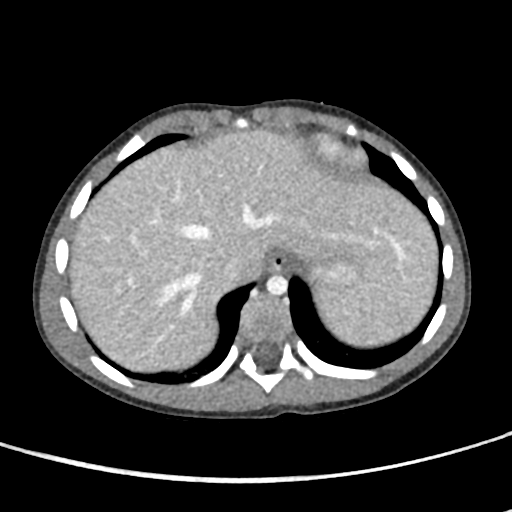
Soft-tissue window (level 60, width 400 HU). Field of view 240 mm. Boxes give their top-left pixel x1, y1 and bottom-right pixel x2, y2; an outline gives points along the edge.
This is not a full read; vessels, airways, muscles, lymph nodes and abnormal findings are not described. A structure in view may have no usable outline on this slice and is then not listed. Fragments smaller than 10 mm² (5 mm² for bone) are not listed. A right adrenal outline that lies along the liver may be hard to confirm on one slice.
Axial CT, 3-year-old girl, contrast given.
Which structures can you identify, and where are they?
The liver is at outline [256, 131, 297, 138, 315, 162, 332, 172, 378, 178, 406, 199, 432, 232, 392, 233, 383, 238, 364, 260, 301, 257, 284, 245, 269, 244, 261, 255, 260, 275, 230, 287, 217, 298, 214, 308, 216, 337, 203, 356, 183, 367, 153, 371, 138, 371, 120, 364, 87, 332, 72, 290, 72, 245, 87, 208, 114, 177, 153, 152, 167, 148, 196, 148, 216, 136]; area 104.2 cm². Right lung: outline [167, 134, 180, 135, 181, 138, 176, 139, 165, 145, 161, 145, 127, 162, 132, 155, 135, 154, 149, 142, 159, 136]; outline [245, 287, 248, 289, 247, 297, 239, 310, 237, 329, 231, 345, 219, 364, 209, 369, 202, 364, 216, 348, 220, 337, 221, 327, 218, 316, 218, 305, 226, 295]; area 4.2 cm². Esophagus: x1=268 y1=252 x2=286 y2=273. Left lung at outline [295, 277, 300, 278, 309, 288, 324, 326, 338, 340, 355, 348, 374, 348, 396, 341, 421, 322, 438, 291, 438, 302, 421, 337, 404, 354, 378, 367, 344, 367, 317, 357, 296, 333, 290, 315, 288, 297, 288, 285]; outline [364, 144, 375, 148, 392, 159, 400, 171, 411, 181, 425, 200, 428, 215, 422, 212, 399, 191, 372, 173]; area 12.4 cm². The heart is at outline [323, 129, 342, 136, 353, 144, 359, 146, 364, 151, 367, 158, 365, 169, 357, 173, 347, 173, 331, 169, 318, 162, 308, 152, 306, 142, 313, 133]; area 4.1 cm². Stomach: outline [312, 260, 362, 261, 363, 264, 361, 266, 360, 276, 357, 281, 350, 287, 345, 287, 329, 283, 320, 279, 308, 277, 306, 274, 306, 269]; area 2.7 cm². Spleen at outline [401, 232, 428, 233, 435, 241, 437, 277, 427, 310, 413, 328, 388, 343, 371, 347, 344, 343, 322, 320, 311, 282, 320, 281, 346, 289, 353, 287, 374, 248, 387, 237]; area 20.8 cm². Bone: x1=55 y1=239 x2=68 y2=272; x1=60 y1=297 x2=76 y2=330; x1=70 y1=182 x2=91 y2=218; outline [92, 356, 99, 358, 117, 370, 132, 385, 129, 386, 121, 384, 102, 373, 92, 362]; x1=117 y1=135 x2=144 y2=160; outline [232, 346, 236, 347, 237, 355, 230, 366, 218, 379, 204, 385, 191, 385, 215, 370, 225, 360]; outline [248, 353, 251, 356, 256, 367, 255, 371, 258, 374, 283, 374, 282, 377, 269, 391, 267, 392, 259, 383, 240, 367, 241, 362]; outline [286, 344, 289, 346, 292, 357, 298, 364, 302, 368, 308, 369, 311, 372, 312, 376, 310, 379, 308, 379, 301, 371, 294, 367, 285, 370, 280, 367, 280, 362, 283, 357, 283, 351]; outline [299, 341, 301, 341, 314, 356, 327, 364, 344, 368, 366, 370, 375, 373, 371, 377, 364, 379, 338, 378, 320, 374, 310, 367, 298, 352, 297, 343]; x1=391 y1=152 x2=416 y2=179; x1=422 y1=305 x2=445 y2=343; x1=428 y1=196 x2=444 y2=224; x1=442 y1=245 x2=452 y2=278. Body surface (skin): outline [283, 99, 331, 104, 365, 118, 405, 147, 443, 189, 463, 231, 471, 275, 467, 318, 451, 348, 419, 378, 371, 406, 336, 415, 286, 415, 258, 422, 188, 421, 153, 415, 118, 401, 68, 370, 50, 352, 40, 335, 33, 311, 32, 291, 44, 232, 73, 179, 122, 132, 163, 108, 186, 103, 250, 104].